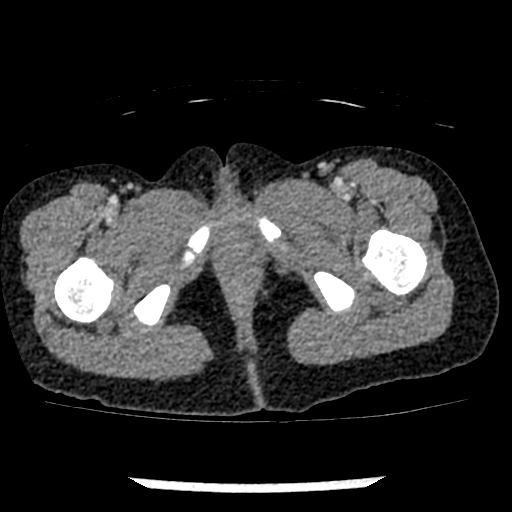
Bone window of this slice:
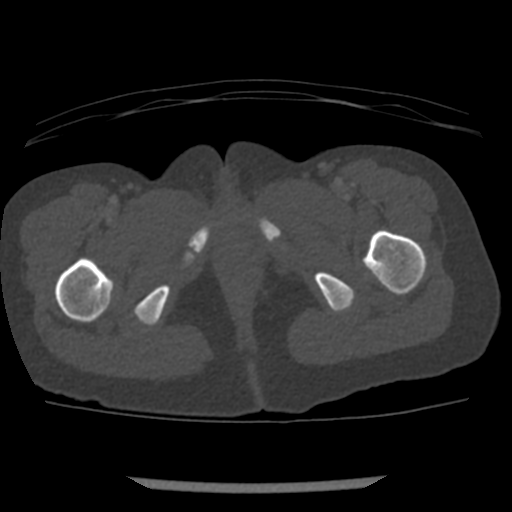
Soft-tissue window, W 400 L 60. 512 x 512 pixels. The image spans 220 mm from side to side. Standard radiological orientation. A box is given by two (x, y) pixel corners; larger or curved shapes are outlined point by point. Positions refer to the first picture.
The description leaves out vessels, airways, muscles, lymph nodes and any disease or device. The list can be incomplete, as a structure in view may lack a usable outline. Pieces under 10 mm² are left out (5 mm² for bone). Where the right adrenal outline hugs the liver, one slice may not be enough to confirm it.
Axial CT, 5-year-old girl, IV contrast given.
On this slice:
[{"structure": "right proximal femur", "location": ["outline (83, 256) (91, 259) (114, 281) (108, 308) (91, 323) (75, 321) (67, 317) (58, 306) (54, 296) (54, 287) (59, 274)"]},
{"structure": "rectum", "location": ["(231, 274)-(245, 288)"]},
{"structure": "left proximal femur", "location": ["outline (379, 229) (386, 229) (410, 237) (422, 247) (425, 253) (426, 264) (423, 276) (417, 285) (405, 294) (396, 294) (390, 291) (362, 261) (371, 235)"]},
{"structure": "other bones", "location": ["outline (164, 284) (169, 286) (170, 291) (159, 319) (151, 325) (140, 321) (134, 313) (134, 308) (152, 290)", "(188, 226)-(208, 252)", "(259, 218)-(280, 241)", "outline (320, 271) (331, 274) (347, 284) (353, 290) (354, 297) (349, 307) (339, 311) (334, 311) (328, 305) (314, 279) (314, 275)"]},
{"structure": "outer skin contour", "location": ["outline (239, 144) (259, 145) (293, 159) (304, 159) (346, 146) (387, 146) (417, 153) (440, 167) (453, 181) (470, 210) (497, 284) (497, 320) (483, 350) (467, 363) (443, 373) (370, 387) (295, 413) (210, 417) (131, 411) (65, 397) (39, 384) (22, 358) (1, 304) (4, 300) (0, 271) (1, 212) (9, 201) (33, 180) (66, 168) (113, 164) (150, 175) (162, 171) (192, 149) (222, 149)"]}]